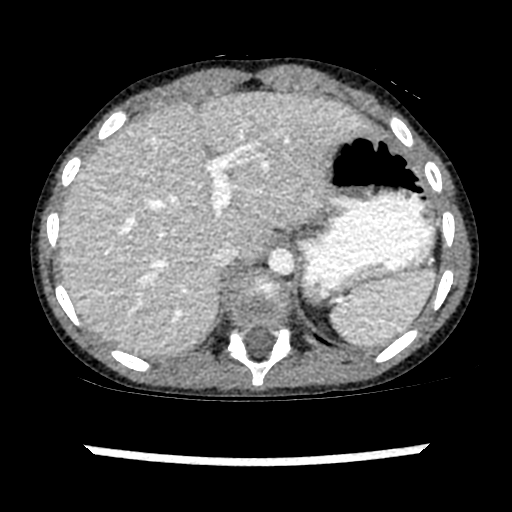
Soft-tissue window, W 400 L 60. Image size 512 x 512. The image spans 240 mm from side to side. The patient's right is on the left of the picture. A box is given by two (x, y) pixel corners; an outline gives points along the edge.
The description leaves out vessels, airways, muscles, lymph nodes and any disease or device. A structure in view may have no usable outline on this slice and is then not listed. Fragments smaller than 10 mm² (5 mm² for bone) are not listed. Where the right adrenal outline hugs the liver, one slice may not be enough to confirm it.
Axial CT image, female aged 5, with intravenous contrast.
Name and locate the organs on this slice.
[{"structure": "spinal canal", "location": ["(243, 326)-(275, 357)"]},
{"structure": "liver", "location": ["outline (266, 90) (308, 93) (337, 100) (373, 128) (352, 129) (333, 142) (325, 166) (322, 217) (309, 226) (275, 230) (259, 258) (226, 266) (219, 279) (219, 314) (207, 333) (186, 353) (177, 357) (149, 358) (105, 340) (78, 313) (60, 264) (62, 205) (80, 170) (106, 139) (150, 110) (195, 98)"]},
{"structure": "spleen", "location": ["outline (432, 264) (436, 275) (431, 292) (415, 320) (398, 335) (374, 345) (355, 345) (336, 332) (329, 314) (349, 291) (373, 280)"]},
{"structure": "stomach", "location": ["outline (357, 131) (369, 131) (383, 137) (411, 160) (433, 203) (435, 246) (430, 256) (417, 267) (363, 281) (316, 304) (301, 292) (302, 256) (296, 236) (323, 221) (327, 212) (327, 172) (332, 150) (342, 137)"]},
{"structure": "bones", "location": ["(46, 214)-(58, 244)", "(56, 286)-(77, 323)", "(62, 158)-(79, 184)", "(99, 112)-(125, 138)", "(113, 350)-(147, 371)", "outline (281, 330) (287, 331) (289, 335) (289, 350) (283, 357) (271, 366) (264, 375) (261, 383) (256, 385) (252, 381) (252, 373) (250, 369) (231, 354) (229, 350) (230, 339) (232, 335) (237, 334) (243, 343) (247, 358) (252, 362) (262, 363) (270, 357) (277, 339) (277, 334)", "(260, 284)-(271, 291)", "outline (409, 331) (414, 331) (415, 337) (408, 345) (389, 359) (384, 361) (378, 360) (378, 356) (390, 344)", "(391, 118)-(412, 145)", "(425, 163)-(441, 190)", "(434, 271)-(453, 307)", "(442, 213)-(454, 243)"]},
{"structure": "skin surface", "location": ["outline (275, 57) (316, 60) (365, 76) (392, 94) (443, 150) (463, 186) (477, 231) (477, 274) (461, 318) (447, 338) (419, 364) (390, 381) (353, 391) (284, 399) (197, 399) (141, 391) (99, 375) (80, 361) (58, 337) (46, 317) (34, 284) (30, 255) (32, 222) (53, 165) (98, 111) (138, 80) (212, 58)"]}]